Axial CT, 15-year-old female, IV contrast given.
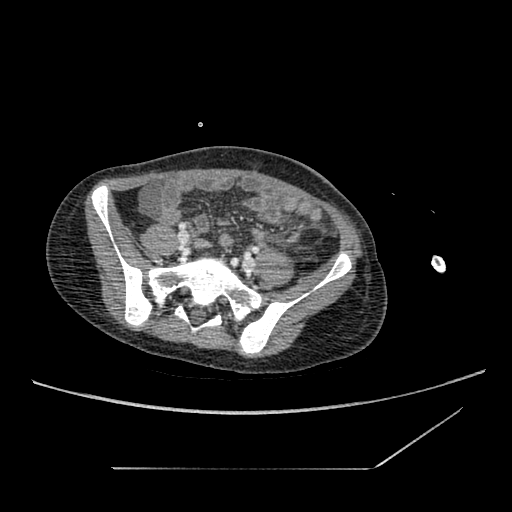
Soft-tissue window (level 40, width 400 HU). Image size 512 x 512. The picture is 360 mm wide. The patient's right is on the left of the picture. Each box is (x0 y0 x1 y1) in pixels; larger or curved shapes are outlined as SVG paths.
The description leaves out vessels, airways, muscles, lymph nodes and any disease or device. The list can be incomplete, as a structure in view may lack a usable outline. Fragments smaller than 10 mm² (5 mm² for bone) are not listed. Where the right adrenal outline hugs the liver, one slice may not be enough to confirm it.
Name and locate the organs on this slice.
| Structure | Location |
|---|---|
| Small intestine | outline M245 175L272 180L295 194L309 198L321 210L319 219L312 221L307 215L295 211L286 213L279 222H268L241 203L244 199L254 197L257 192L243 189L236 184L228 189L219 188L213 191L200 187L183 191L180 193L177 204L181 213L179 220L175 223L161 221L163 191L169 178L173 176L200 178L230 176L239 180Z; (186 215 210 248); (216 218 231 225); (219 233 233 249); (250 228 266 240); (287 232 300 242) |
| Bones | outline M101 186H105L107 189V222L110 228L111 236L92 202L93 192Z; outline M115 245L124 261L128 265L138 268L142 273L141 291L144 297L149 302L151 309L147 318L137 325L130 323L126 320L125 317V276L118 253L114 246Z; outline M203 259L220 262L245 286L260 296V304L256 308L250 305L246 314L228 324L220 323L201 327L213 319L219 311H232L230 301L221 293L207 304H201L194 301L192 290L187 285H181L165 295L161 307L149 283L150 270L174 267Z; (175 306 188 321); outline M304 294L307 295L288 307L282 313L272 328L265 344L259 351L252 353L244 351L240 342V338L244 329L252 322L257 321L264 314L271 303L275 301L288 303L301 297Z; outline M342 253H344L349 258L351 267L343 275L330 280L315 289L314 288L328 275L334 266L336 260Z |
| Skin surface | outline M211 146L254 148L296 160L328 180L360 213L371 232L387 292L383 321L365 348L345 359L302 371L232 373L161 357L119 341L80 316L61 297L48 270L46 244L54 215L67 194L79 182L100 170Z |